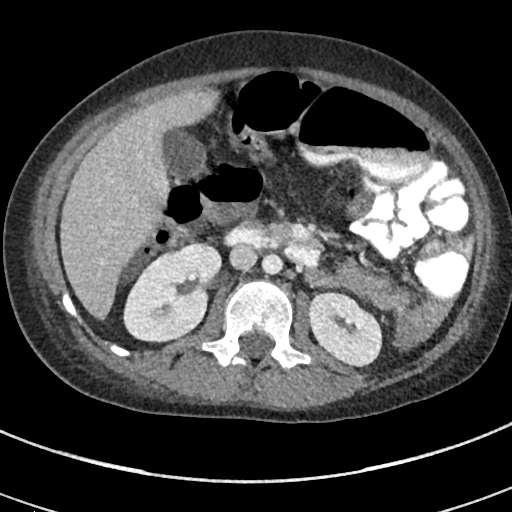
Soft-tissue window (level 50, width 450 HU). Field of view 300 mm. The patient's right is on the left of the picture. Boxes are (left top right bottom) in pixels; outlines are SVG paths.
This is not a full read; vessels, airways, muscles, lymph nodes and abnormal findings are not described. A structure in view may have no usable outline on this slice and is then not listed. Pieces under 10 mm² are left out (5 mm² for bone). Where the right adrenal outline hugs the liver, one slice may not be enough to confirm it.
Transverse CT slice, male aged 7, with contrast.
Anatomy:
Spinal canal at (239 329 273 357). The liver is at outline M207 86L217 87L223 92L217 107L198 123L167 126L159 134L158 150L167 183L166 196L145 236L119 272L110 310L98 320L74 293L64 270L59 246L60 215L74 173L94 146L131 115L180 92Z. The gallbladder is at (161 127 207 179). Stomach: outline M335 83L383 100L419 123L433 142V153L427 165L409 179L392 184L374 177L351 158L324 166L305 161L296 146V127L308 107Z. Pancreas: outline M270 223L287 224L290 227L291 233L295 238H313L319 240L323 243L324 248L319 249L300 243H285L280 245L276 244L271 241L266 233L265 226Z. The duodenum is at outline M245 220L258 222L262 226L269 241L276 246L301 245L320 251L321 254L317 265L314 268L300 265L273 251L256 248L245 243L240 242L233 245L223 243L226 235L235 226Z. Small intestine: outline M272 69L298 72L324 86L304 109L294 126L282 133H264L249 126L242 117L235 99L236 90L241 83L254 74Z; outline M437 156L443 158L465 183L469 215L463 230L473 234L475 242L467 274L453 305L432 334L416 345L419 330L408 316L373 305L346 289L312 287L302 275L306 269L324 271L337 259L349 254L370 272L386 274L420 291L411 267L389 261L372 243L348 226L364 216L372 205V194L362 181L364 174L387 186H398L419 175Z. Large intestine at outline M231 106L237 109L247 127L267 139L276 157L275 164L265 174L256 211L159 252L125 287H120L124 266L160 214L173 181L194 180L217 161H250L246 154L238 153L231 146L226 136L224 116Z; (329 182 370 219); (391 316 416 354). Right kidney: outline M196 242L212 246L222 260L221 268L210 281L189 279L181 281L176 287L180 295L199 287L206 288V308L200 322L171 341L149 342L132 336L124 327L122 311L126 296L138 276L162 254Z. The left kidney is at outline M324 292L339 293L349 297L375 318L381 332L382 343L378 355L372 362L362 366L348 365L330 354L318 342L310 325L309 305L313 297Z. The bones are at (63 294 75 314); (111 345 128 355); outline M261 281L274 285L286 295L291 307L289 344L294 350L309 356V363L283 367L271 354L276 344L275 340L268 332L258 329L245 330L238 336L239 349L234 355L245 363L234 364L231 361L224 366L212 351L202 348L205 342H215L225 335L226 308L238 289L245 284Z. The skin surface is at outline M250 29L334 36L388 54L435 86L463 116L487 152L510 198V315L486 360L455 387L392 411L329 423L161 415L119 407L76 390L60 379L26 340L1 274V220L19 173L33 150L75 105L138 62L190 40Z.